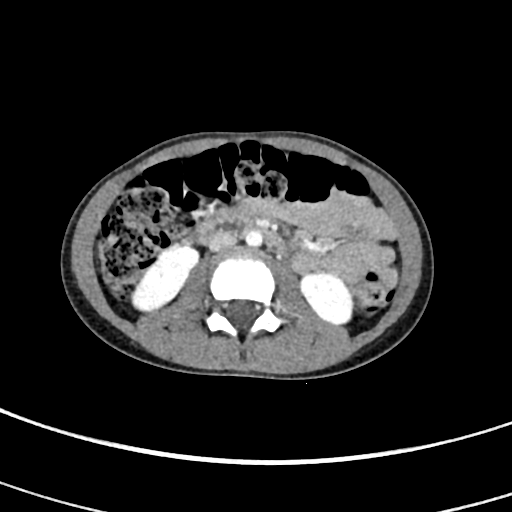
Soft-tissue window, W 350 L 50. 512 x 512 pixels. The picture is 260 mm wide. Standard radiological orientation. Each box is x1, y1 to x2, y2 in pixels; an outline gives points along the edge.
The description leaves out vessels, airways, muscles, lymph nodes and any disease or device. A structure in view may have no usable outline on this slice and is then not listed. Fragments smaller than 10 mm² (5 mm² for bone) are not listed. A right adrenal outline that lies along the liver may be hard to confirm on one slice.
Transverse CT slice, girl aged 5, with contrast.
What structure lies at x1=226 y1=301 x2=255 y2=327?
Spinal canal.
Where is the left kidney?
At x1=300 y1=273 x2=352 y2=324.
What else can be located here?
- Duodenum: outline [220, 214, 234, 214, 249, 218, 253, 221, 253, 226, 242, 237, 236, 237, 227, 231, 218, 230, 214, 233, 211, 240, 208, 243, 199, 243, 196, 240, 196, 232, 198, 228, 209, 219]; outline [263, 229, 273, 231, 280, 237, 287, 254, 285, 256, 268, 249, 261, 232]
- Small intestine: outline [335, 191, 370, 198, 387, 213, 396, 233, 398, 278, 395, 286, 383, 281, 374, 269, 365, 271, 353, 287, 330, 272, 300, 274, 292, 269, 295, 250, 323, 255, 348, 242, 350, 240, 345, 236, 320, 237, 281, 220, 216, 212, 249, 199, 318, 204, 327, 201]
- Large intestine: outline [242, 139, 255, 139, 346, 164, 364, 175, 370, 192, 360, 196, 333, 189, 326, 199, 311, 203, 260, 197, 249, 197, 244, 201, 213, 201, 205, 208, 191, 212, 196, 221, 195, 227, 157, 254, 137, 282, 130, 300, 117, 299, 100, 275, 96, 238, 102, 218, 119, 191, 137, 173, 153, 164]; x1=353 y1=271 x2=394 y2=316
- Right kidney: outline [181, 246, 189, 246, 199, 255, 199, 259, 191, 268, 182, 287, 172, 299, 153, 311, 137, 309, 132, 302, 132, 298, 143, 276, 163, 252]
- Skeleton: x1=207 y1=312 x2=235 y2=335; x1=211 y1=258 x2=274 y2=305; outline [267, 309, 280, 321, 277, 327, 273, 331, 268, 331, 263, 328, 252, 331, 251, 329, 255, 321]
- Outer skin contour: outline [275, 131, 303, 132, 337, 142, 380, 167, 411, 197, 425, 222, 433, 252, 429, 299, 412, 330, 389, 351, 364, 365, 311, 379, 202, 375, 169, 370, 130, 357, 94, 334, 68, 299, 60, 264, 66, 228, 87, 192, 117, 167, 177, 136, 200, 132, 253, 136]